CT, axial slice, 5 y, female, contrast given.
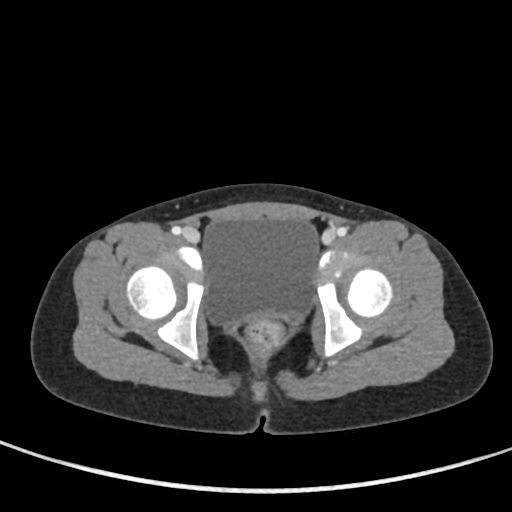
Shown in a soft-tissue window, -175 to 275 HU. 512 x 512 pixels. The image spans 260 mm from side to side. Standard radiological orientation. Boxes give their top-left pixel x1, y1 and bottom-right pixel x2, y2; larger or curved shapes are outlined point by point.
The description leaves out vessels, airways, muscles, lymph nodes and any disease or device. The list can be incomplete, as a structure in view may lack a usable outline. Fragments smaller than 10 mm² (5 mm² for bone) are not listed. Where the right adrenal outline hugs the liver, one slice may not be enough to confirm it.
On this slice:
| Structure | Location |
|---|---|
| Right femoral head | x1=127 y1=268 x2=175 y2=317 |
| Urinary bladder | outline [266, 217, 300, 219, 315, 229, 318, 254, 313, 304, 307, 312, 299, 315, 256, 312, 231, 323, 214, 324, 206, 314, 204, 232, 216, 220] |
| Rectum | x1=245 y1=320 x2=284 y2=362 |
| Uterus and cervix | x1=245 y1=314 x2=281 y2=321 |
| Left femoral head | x1=348 y1=269 x2=391 y2=316 |
| Other bones | outline [191, 282, 203, 287, 195, 324, 197, 349, 197, 357, 195, 359, 163, 340, 158, 334, 158, 330, 161, 327, 186, 307, 187, 286]; x1=179 y1=247 x2=201 y2=269; outline [327, 283, 333, 284, 337, 302, 344, 310, 345, 314, 361, 330, 358, 339, 331, 355, 326, 355, 325, 352, 325, 319, 318, 295, 318, 287]; x1=320 y1=252 x2=331 y2=267 |
| Skin surface | outline [255, 183, 300, 186, 373, 206, 404, 218, 438, 240, 462, 269, 489, 325, 492, 360, 481, 387, 459, 405, 430, 417, 377, 429, 309, 437, 277, 437, 265, 433, 225, 437, 166, 431, 97, 416, 54, 396, 36, 374, 30, 339, 38, 304, 62, 257, 90, 233, 136, 210, 209, 188] |